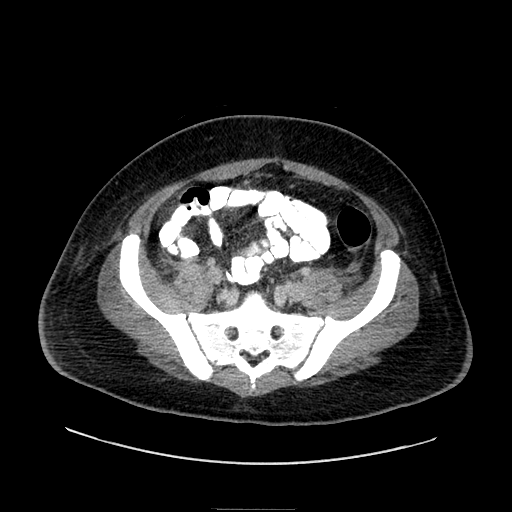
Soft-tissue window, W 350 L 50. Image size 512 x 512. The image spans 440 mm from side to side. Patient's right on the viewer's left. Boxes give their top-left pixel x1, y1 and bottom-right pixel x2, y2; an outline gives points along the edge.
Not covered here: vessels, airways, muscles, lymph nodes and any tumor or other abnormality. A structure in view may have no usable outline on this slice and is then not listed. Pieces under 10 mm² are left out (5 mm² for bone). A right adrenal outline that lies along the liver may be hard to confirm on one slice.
Transverse CT slice, male aged 15, with intravenous and oral contrast.
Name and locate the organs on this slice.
| Structure | Location |
|---|---|
| Small intestine | outline [192, 186, 260, 187, 300, 200, 327, 218, 329, 248, 321, 257, 306, 262, 296, 262, 283, 256, 273, 259, 263, 266, 259, 279, 251, 285, 230, 283, 227, 272, 232, 252, 246, 247, 261, 235, 258, 206, 253, 203, 219, 212, 217, 218, 223, 239, 217, 247, 208, 233, 206, 219, 196, 220, 189, 230, 202, 253, 191, 258, 180, 257, 161, 246, 158, 231, 171, 215, 178, 199] |
| Large intestine | outline [349, 204, 363, 210, 367, 214, 372, 225, 372, 234, 369, 241, 363, 247, 355, 251, 351, 251, 344, 246, 336, 231, 335, 226, 335, 219, 338, 212, 344, 206] |
| Bones | outline [131, 234, 139, 239, 138, 270, 145, 294, 164, 313, 183, 313, 187, 321, 190, 312, 212, 314, 237, 309, 253, 294, 257, 294, 270, 310, 281, 314, 323, 320, 329, 316, 346, 321, 356, 316, 373, 297, 381, 274, 380, 254, 383, 251, 390, 250, 397, 255, 399, 269, 389, 303, 344, 337, 314, 374, 303, 379, 295, 376, 308, 358, 324, 327, 322, 325, 301, 361, 293, 367, 274, 366, 257, 377, 252, 387, 249, 376, 235, 364, 218, 364, 216, 359, 207, 360, 212, 371, 206, 379, 192, 373, 168, 331, 126, 291, 120, 279, 120, 254, 123, 240] with a hole [189, 321, 198, 338, 197, 341, 187, 324] with a hole [273, 325, 284, 330, 277, 341, 269, 336] with a hole [228, 326, 235, 326, 239, 332, 239, 337, 233, 342, 224, 334] with a hole [198, 342, 201, 344, 206, 354, 205, 355, 200, 351, 197, 344] with a hole [241, 349, 253, 354, 268, 349, 270, 355, 252, 368, 238, 354] |
| Skin surface | outline [231, 114, 291, 116, 339, 126, 374, 145, 404, 172, 435, 221, 471, 333, 471, 363, 455, 386, 419, 403, 363, 419, 326, 425, 263, 425, 152, 411, 82, 385, 51, 366, 38, 335, 40, 302, 85, 208, 123, 166, 154, 143, 192, 124] |